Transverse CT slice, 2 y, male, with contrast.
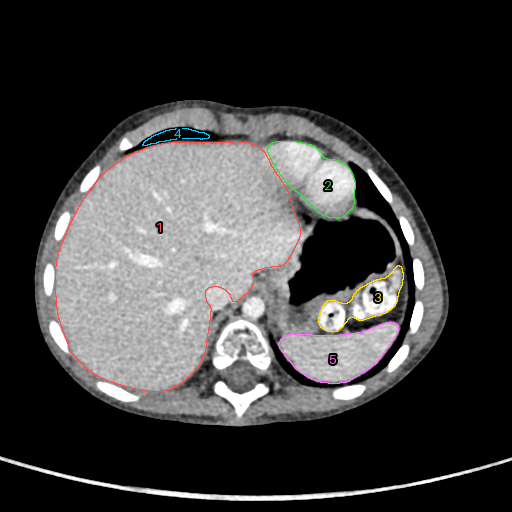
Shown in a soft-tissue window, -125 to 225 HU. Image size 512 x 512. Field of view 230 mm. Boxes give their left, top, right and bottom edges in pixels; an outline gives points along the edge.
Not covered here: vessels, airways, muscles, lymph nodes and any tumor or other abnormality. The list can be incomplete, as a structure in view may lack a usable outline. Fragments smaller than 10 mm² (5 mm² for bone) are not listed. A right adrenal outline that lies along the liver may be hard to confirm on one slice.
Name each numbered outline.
1: liver
2: heart
3: large intestine
4: right lung
5: spleen
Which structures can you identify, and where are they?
Liver at outline (234, 141) (260, 147) (287, 188) (300, 227) (299, 239) (290, 257) (283, 265) (255, 271) (251, 288) (237, 301) (232, 301) (230, 295) (217, 286) (205, 291) (211, 308) (205, 352) (195, 370) (178, 385) (163, 391) (146, 391) (97, 376) (69, 351) (56, 308) (56, 259) (78, 206) (107, 169) (134, 152) (168, 142). Right lung: outline (175, 128) (188, 128) (199, 132) (204, 132) (208, 134) (209, 137) (202, 139) (177, 138) (142, 145) (143, 142) (151, 136) (165, 130). Spinal canal at left=224, top=363, right=259, bottom=390. Heart at outline (275, 141) (311, 144) (325, 158) (343, 162) (350, 169) (355, 181) (352, 208) (338, 218) (328, 217) (316, 211) (284, 181) (272, 163) (267, 148). Stomach: outline (296, 196) (316, 213) (329, 219) (341, 219) (356, 209) (377, 215) (396, 237) (400, 256) (387, 274) (358, 287) (347, 301) (326, 299) (317, 315) (316, 331) (282, 333) (278, 328) (274, 301) (267, 288) (267, 276) (271, 269) (282, 267) (289, 261) (300, 239) (302, 226) (293, 204). Spleen at outline (390, 321) (398, 325) (398, 331) (391, 343) (375, 364) (346, 382) (328, 383) (311, 379) (293, 366) (278, 345) (280, 339) (288, 334) (350, 334). Large intestine at outline (397, 265) (402, 268) (403, 279) (397, 301) (390, 310) (363, 320) (350, 317) (337, 331) (327, 331) (320, 327) (318, 317) (323, 304) (327, 300) (346, 303) (360, 287) (373, 280) (384, 278). Left lung at outline (357, 168) (367, 176) (391, 210) (398, 224) (405, 249) (410, 261) (409, 270) (406, 264) (405, 250) (403, 244) (395, 229) (385, 217) (370, 207) (362, 205) (360, 203) (356, 194) (357, 182) (355, 169). The bones are at left=44, top=266, right=53, bottom=293; left=50, top=323, right=66, bottom=349; left=55, top=214, right=69, bottom=238; left=81, top=168, right=98, bottom=190; left=99, top=382, right=135, bottom=401; left=214, top=320, right=270, bottom=369; outline (220, 382) (236, 394) (243, 394) (248, 392) (258, 385) (264, 386) (266, 391) (262, 395) (251, 401) (245, 410) (239, 414) (236, 411) (233, 404) (216, 391) (216, 386); left=335, top=386, right=362, bottom=399; left=370, top=173, right=391, bottom=199; left=389, top=346, right=407, bottom=370; left=401, top=219, right=413, bottom=242; left=410, top=303, right=423, bottom=330; left=414, top=261, right=423, bottom=286. Skin surface: outline (181, 100) (208, 100) (238, 106) (295, 106) (321, 112) (358, 132) (398, 175) (419, 207) (435, 241) (445, 273) (448, 306) (437, 340) (422, 360) (397, 383) (357, 407) (328, 417) (252, 427) (225, 427) (155, 419) (116, 408) (80, 386) (56, 360) (42, 335) (34, 295) (36, 255) (50, 213) (74, 172) (113, 128) (141, 110).